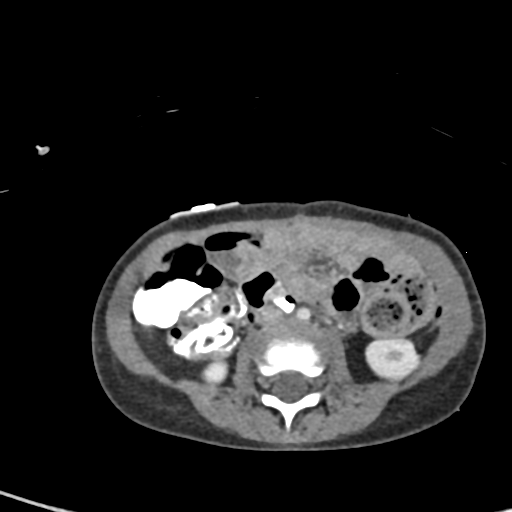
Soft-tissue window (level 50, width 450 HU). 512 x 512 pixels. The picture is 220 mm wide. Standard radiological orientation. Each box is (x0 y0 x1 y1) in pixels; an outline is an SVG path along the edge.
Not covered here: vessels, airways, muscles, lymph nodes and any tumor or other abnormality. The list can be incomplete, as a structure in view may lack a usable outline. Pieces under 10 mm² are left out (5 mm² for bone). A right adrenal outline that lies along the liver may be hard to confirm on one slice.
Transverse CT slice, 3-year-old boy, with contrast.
On this slice:
Small intestine: outline M284 225L335 227L358 232L418 259L422 268L396 270L365 299L359 319L353 326L331 321L309 304H302L291 313L275 306L257 311L249 305L238 280L208 256L203 240L208 233L219 230Z
Large intestine: outline M186 241L201 245L207 257L236 280L245 301L256 315L235 350L226 358L183 359L169 348L164 329L141 325L134 319L132 301L144 273L163 251Z; outline M412 269L420 270L425 274L433 296L443 308L440 317L405 335L380 338L368 334L361 325V312L367 299L382 288L396 272Z
Right kidney: (202 360 228 385)
Left kidney: (364 339 419 381)
Bones: (260 341 322 376); outline M312 393L319 394L317 402L312 406H307L299 409L293 415L289 427L286 426L285 418L277 408L270 405H266L262 401V396L266 394L274 396L284 403L292 404Z
Skin surface: outline M322 200L346 202L415 218L442 232L457 247L475 282L485 320L481 362L460 406L439 423L399 439L363 447L319 451L223 447L156 431L125 415L100 383L93 360L91 332L102 286L128 247L166 218L201 205Z